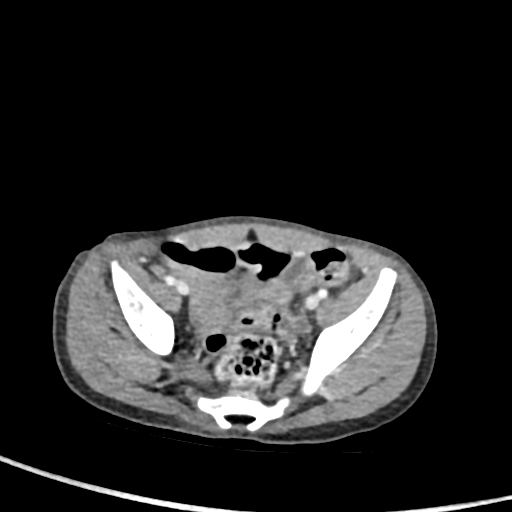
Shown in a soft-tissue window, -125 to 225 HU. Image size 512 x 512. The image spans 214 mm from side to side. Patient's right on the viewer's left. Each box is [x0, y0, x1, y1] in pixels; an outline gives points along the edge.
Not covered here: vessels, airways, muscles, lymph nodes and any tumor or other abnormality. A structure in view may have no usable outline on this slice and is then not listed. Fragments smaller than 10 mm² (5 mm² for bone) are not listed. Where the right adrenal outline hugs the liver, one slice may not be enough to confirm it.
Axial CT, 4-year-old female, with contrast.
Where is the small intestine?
Outline 247,241 306,252 309,263 294,299 284,306 267,299 254,301 242,306 224,329 207,331 198,337 188,318 190,290 186,278 216,280 231,275 239,263 234,245.
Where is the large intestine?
At [157, 239, 237, 278]; outline 260,301 282,308 291,317 291,326 273,384 268,391 263,392 223,385 214,376 214,358 202,348 202,336 225,330 242,308; [299, 246, 349, 293].
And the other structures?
Bones: outline 113,262 116,262 137,286 171,318 174,336 168,353 158,354 152,351 129,326 114,288 112,278; outline 238,395 242,398 254,399 268,408 275,406 280,400 283,399 287,399 288,402 281,415 269,419 254,430 250,430 247,427 256,419 253,415 247,413 225,414 223,418 230,424 230,426 223,428 210,413 202,410 198,405 200,398 214,400; outline 383,268 394,271 396,277 387,304 377,323 366,338 322,379 315,391 305,393 303,387 313,349 320,334 327,327 345,319 366,300
Skin surface: outline 234,215 287,220 330,234 366,240 393,251 413,268 431,298 437,345 429,379 403,413 375,429 331,443 275,446 201,438 139,425 96,409 71,390 54,355 52,314 58,287 72,262 86,249 114,234 163,229